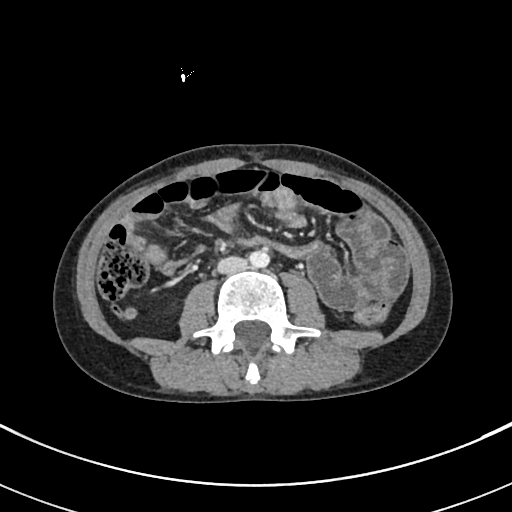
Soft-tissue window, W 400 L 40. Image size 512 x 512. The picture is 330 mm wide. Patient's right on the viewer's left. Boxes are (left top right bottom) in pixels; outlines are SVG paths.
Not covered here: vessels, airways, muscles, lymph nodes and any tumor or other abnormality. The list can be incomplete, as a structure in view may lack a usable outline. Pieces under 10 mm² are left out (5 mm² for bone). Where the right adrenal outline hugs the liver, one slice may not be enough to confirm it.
Axial CT image, boy, 5 years old, with contrast.
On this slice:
Large intestine: outline M117 222H121L127 227V243L147 260L149 275L143 285L129 289L115 301H109L101 296L96 283V275L102 244L110 228Z; (110 304 137 319); (353 301 390 325); 15.5 cm²
Small intestine: outline M240 168L324 178L359 195L383 219L392 238L405 251L409 275L400 295L392 301H373L351 310L330 307L311 282L304 260L264 244L242 245L202 219L239 202L237 224L244 238L263 237L290 246L321 240L331 248L342 272L353 274L357 269L350 247L335 231L338 218L301 201L297 202L295 211L307 222L302 227H292L277 219L276 209L263 205L257 193L211 197L198 208H191L185 202L170 203L157 218L138 221L133 231L148 243L159 245L173 261L190 255L197 243L206 247L169 276L161 273L130 244V231L122 217L137 201L171 182Z; 69.9 cm²
Bones: outline M244 272L273 278L281 289L287 320L294 326L318 330L320 334L299 335L295 339L293 350L287 353L279 345L278 351L273 349L271 328L267 322L257 318L242 319L233 327L232 348L224 351L222 347L215 354L212 351V338L209 335L195 337L194 333L216 324L218 300L223 284L230 276Z; (246 363 259 383)
Skin surface: outline M218 144H298L331 152L378 178L422 218L445 258L452 306L441 343L419 368L384 387L339 397L304 401L184 403L117 391L91 377L72 359L56 328L53 291L60 259L74 230L105 196L138 172L180 152Z